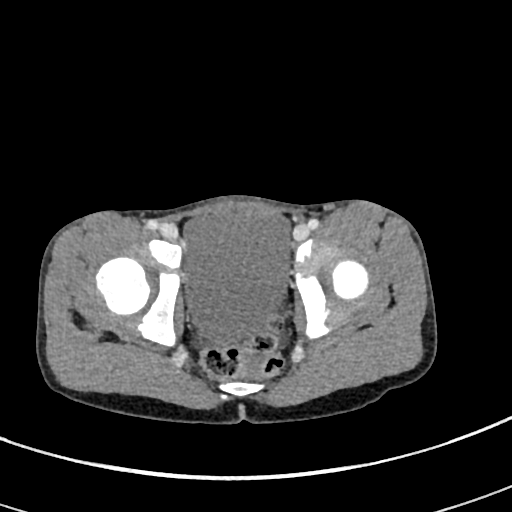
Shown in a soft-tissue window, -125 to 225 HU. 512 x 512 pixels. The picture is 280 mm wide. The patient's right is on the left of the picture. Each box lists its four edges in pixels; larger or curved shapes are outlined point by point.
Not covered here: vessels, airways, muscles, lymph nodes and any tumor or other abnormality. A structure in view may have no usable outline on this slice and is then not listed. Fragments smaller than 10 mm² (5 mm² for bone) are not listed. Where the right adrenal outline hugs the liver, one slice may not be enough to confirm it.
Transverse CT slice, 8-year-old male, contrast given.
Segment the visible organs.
Large intestine: left=242, top=314, right=285, bottom=381; 6.3 cm²
Urinary bladder: outline (206, 214) (280, 214) (290, 220) (290, 258) (283, 297) (256, 333) (232, 343) (202, 337) (192, 325) (188, 313) (183, 282) (182, 229) (188, 219); 36.0 cm²
Rectum: left=197, top=344, right=242, bottom=383; 4.4 cm²
Right femoral head: left=95, top=257, right=149, bottom=314; 7.1 cm²
Left femoral head: left=333, top=262, right=367, bottom=298; 3.2 cm²
Other bones: outline (162, 274) (175, 274) (179, 279) (179, 286) (173, 306) (174, 340) (170, 345) (165, 345) (145, 337) (139, 329) (144, 316) (158, 296) (160, 290) (160, 276); left=150, top=240, right=181, bottom=267; left=222, top=382, right=260, bottom=395; left=296, top=244, right=309, bottom=260; left=296, top=275, right=327, bottom=337
Skin surface: outline (230, 194) (259, 196) (300, 205) (365, 200) (402, 216) (419, 235) (431, 279) (437, 346) (429, 368) (416, 381) (360, 409) (322, 419) (270, 425) (192, 425) (151, 421) (89, 407) (57, 393) (44, 380) (36, 357) (38, 278) (44, 252) (52, 237) (73, 220) (94, 212) (168, 209)